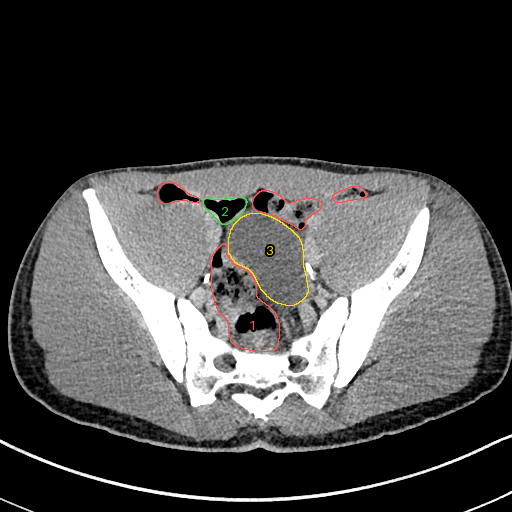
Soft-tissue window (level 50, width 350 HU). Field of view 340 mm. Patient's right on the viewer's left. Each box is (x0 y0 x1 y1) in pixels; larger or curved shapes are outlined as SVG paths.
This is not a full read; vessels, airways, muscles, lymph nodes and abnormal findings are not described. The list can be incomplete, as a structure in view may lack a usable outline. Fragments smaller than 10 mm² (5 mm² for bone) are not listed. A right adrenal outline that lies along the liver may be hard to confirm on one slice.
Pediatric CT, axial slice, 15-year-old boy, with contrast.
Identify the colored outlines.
1: large intestine
2: small intestine
3: urinary bladder
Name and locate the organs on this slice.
- Small intestine: (202 196 247 224)
- Large intestine: (157 181 199 203); outline M223 243L231 261L247 270L253 277L257 297L277 316L279 338L276 348L272 351L244 349L230 341L227 321L218 312L212 296L209 264L212 254Z; outline M261 190L275 192L288 203L304 198L318 199L321 202V207L307 218L305 221V226L302 229H298L269 213L253 209L252 199Z; (332 186 367 202)
- Urinary bladder: outline M249 213L271 216L299 237L308 292L298 303L285 305L270 299L260 289L253 274L234 262L228 253L230 229L240 217Z
- Bones: outline M90 188L94 190L130 263L148 282L175 296L173 303L178 318L177 301L180 298L188 300L204 317L213 337L239 352L287 354V368L292 373L303 371L309 363L305 357L291 353L293 343L311 334L322 314L338 298L347 299L349 313L351 294L386 270L400 250L416 216L425 207L429 220L418 268L386 308L370 348L351 379L341 387L332 382L320 408L308 403L296 391L290 392L265 415V420L256 418L232 396L248 394L262 400L283 389L287 385L285 381L268 387L229 382L214 392L215 399L211 403L191 404L186 365L182 369L183 379L179 382L161 358L141 312L112 279L101 260L88 204L83 196V192Z with a hole M338 338L340 341L337 363L335 343Z with a hole M225 351H231L236 359V368L229 373L216 369L212 361Z
- Skin surface: outline M235 156H293L360 166L402 168L429 174L454 188L481 218L510 275V371L481 399L434 421L365 443L301 453H277L263 449L241 453H202L148 445L80 425L33 399L18 381L10 361L8 310L24 253L56 201L76 181L94 172Z